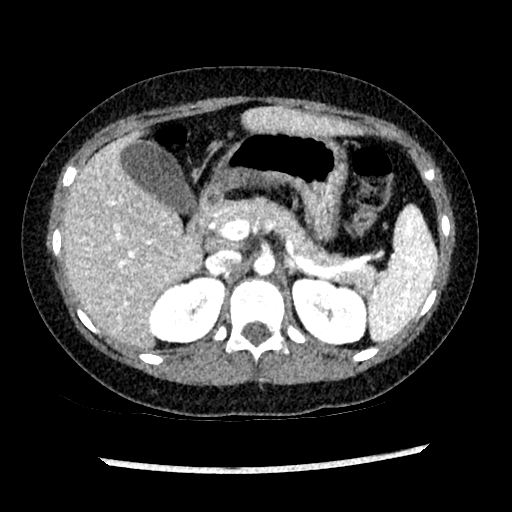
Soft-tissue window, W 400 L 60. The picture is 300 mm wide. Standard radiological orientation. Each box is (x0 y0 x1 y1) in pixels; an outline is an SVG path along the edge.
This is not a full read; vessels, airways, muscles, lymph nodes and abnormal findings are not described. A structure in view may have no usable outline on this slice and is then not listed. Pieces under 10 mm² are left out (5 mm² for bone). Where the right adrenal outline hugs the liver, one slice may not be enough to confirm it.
Transverse CT slice, 9-year-old female, IV contrast given.
Structures:
[{"structure": "liver", "location": ["outline M145 129L149 131L121 146L117 165L133 186L177 214L184 235L203 250L199 269L165 289L151 304L146 325L155 341L152 348L126 343L94 321L72 288L64 251L66 206L80 172L106 145Z", "outline M262 106L284 107L337 120L361 128L369 133L328 135L301 130H249L243 127L240 121L242 113L251 108Z"], "area": "about 65.6 cm² on this slice"},
{"structure": "gallbladder", "location": ["outline M137 140L148 141L159 146L176 161L196 201L195 210L192 213H182L172 209L143 191L125 174L119 163L120 151L126 144Z"], "area": "about 11.5 cm² on this slice"},
{"structure": "right kidney", "location": ["outline M195 278H213L222 282L224 286L221 307L213 326L203 336L193 341H167L155 336L148 324L149 314L155 302L169 288Z"], "area": "about 12.8 cm² on this slice"},
{"structure": "large intestine", "location": ["outline M169 122H180L187 126L189 134L185 144L171 149H167L159 145L154 140L155 131L162 125Z", "outline M364 144H377L385 148L393 162V173L389 199L376 213L375 222L362 234L353 236L347 230L346 224L359 207L356 194L360 182L352 169V152L358 146Z"], "area": "about 12.5 cm² on this slice"},
{"structure": "duodenum", "location": ["outline M208 185H212L218 188L223 194V200L220 207L213 212L206 221L203 230L202 240L200 243H197L188 236L187 224L198 207L200 194L202 190Z"], "area": "about 3.7 cm² on this slice"},
{"structure": "pancreas", "location": ["outline M252 197H263L280 204L296 218L306 234L322 248L332 253L344 254L350 259L331 266H321L308 261L295 249L283 232L272 223L253 225L242 220H232L222 227L219 240H210L206 237L208 221L224 202Z", "outline M361 265H370L374 267L376 270L375 282L367 295L363 296L357 292L351 285L341 283L333 279V277L341 272Z"], "area": "about 14.3 cm² on this slice"},
{"structure": "stomach", "location": ["outline M258 131L324 136L345 151L347 169L341 218L331 242L322 243L312 236L304 220L302 200L291 187L222 190L210 182L223 155L242 137Z"], "area": "about 29.8 cm² on this slice"},
{"structure": "spinal canal", "location": ["outline M253 322H260L264 324L268 332L265 340L258 344L251 343L246 339L244 335V330L246 326Z"]},
{"structure": "left adrenal gland", "location": ["(284 257 296 275)"]},
{"structure": "left kidney", "location": ["outline M301 278L323 280L336 287H348L361 297L366 308V322L360 339L343 344H331L316 338L306 329L292 298V286Z"], "area": "about 13.1 cm² on this slice"},
{"structure": "spleen", "location": ["outline M409 204L415 205L423 217L435 247L437 267L429 290L412 317L389 338L375 341L369 328L368 297L375 288L378 275L395 250L392 242L396 223L401 211Z"], "area": "about 19.5 cm² on this slice"},
{"structure": "skeleton", "location": ["(52 230 61 254)", "(63 166 76 185)", "(78 310 98 331)", "(140 353 162 364)", "(214 326 226 340)", "outline M252 280H262L273 285L281 295L284 310L279 328L282 346L278 350L267 349L263 351L257 359L248 349L226 350L233 327L230 298L240 284Z with a hole M254 320L265 323L273 332L270 338L257 347L253 346L240 333L246 323Z", "(288 326 305 342)", "(353 348 377 361)", "(420 290 435 314)", "(424 169 433 180)", "(441 216 450 235)"]},
{"structure": "outer skin contour", "location": ["outline M208 66H293L358 78L388 92L412 109L442 139L461 166L473 195L479 233L477 264L469 295L459 317L438 347L411 374L383 395L357 405L296 417L192 418L167 413L134 403L96 380L65 351L38 312L24 272L21 233L28 192L48 153L83 116L116 92L168 72Z"]}]